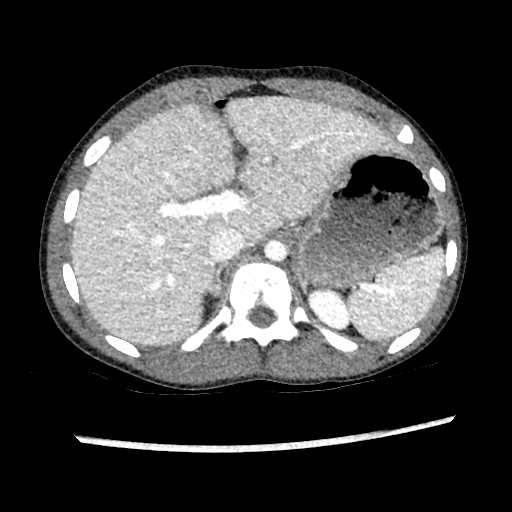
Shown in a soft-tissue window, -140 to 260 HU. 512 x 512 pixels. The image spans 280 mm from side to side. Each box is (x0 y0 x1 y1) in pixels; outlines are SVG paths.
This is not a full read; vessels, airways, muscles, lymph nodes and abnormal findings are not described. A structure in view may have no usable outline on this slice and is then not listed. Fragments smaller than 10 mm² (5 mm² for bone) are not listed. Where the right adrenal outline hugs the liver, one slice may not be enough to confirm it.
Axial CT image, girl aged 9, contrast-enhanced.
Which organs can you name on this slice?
Liver, large intestine, right adrenal gland, spinal canal, stomach, left adrenal gland, left kidney and spleen.
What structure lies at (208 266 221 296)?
Right adrenal gland.
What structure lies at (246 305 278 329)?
Spinal canal.
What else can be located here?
Liver: outline M264 96L312 100L359 114L389 133L413 156L386 150L367 151L355 156L307 216L287 220L251 243H247L234 227L218 228L208 241L207 249L214 271L203 293V310L194 330L184 339L167 345L141 344L119 337L89 311L72 259L76 214L93 168L120 137L160 112L201 103L224 117L227 105L233 100Z
Large intestine: (207 97 230 114)
Stomach: outline M373 152L402 155L419 166L439 202L444 219L443 231L425 250L382 267L368 279H360L344 288L318 285L300 268L298 246L318 217L337 178L355 159Z
Left adrenal gland: (297 272 306 294)
Left kidney: (308 289 349 329)
Spleen: outline M436 246L443 249L444 263L439 287L427 312L410 327L392 337L369 340L361 335L351 320L346 304L348 295L358 288H371L377 274L387 266Z
Bones: outline M64 264H68L74 273L78 286L79 300L77 302L69 294L63 280L62 268Z; (63 190 79 222); outline M105 136L110 141L107 149L93 163L86 165L84 163V156L87 150L92 144Z; outline M107 335L114 336L130 343L137 350L139 355L136 357L130 356L116 349L106 340L105 337Z; outline M250 263H268L285 273L291 292L289 320L297 334L288 340L274 338L265 345L253 337L228 341L221 334L228 326L223 321L195 349L183 350L181 347L185 341L207 325L223 306L230 310L232 318L234 316L235 311L229 299L231 283L240 266Z with a hole M257 301L268 305L278 316L269 327H256L246 318L248 310Z; (293 307 308 321); outline M321 328L328 329L350 340L356 344L357 347L352 351H343L338 349L326 339V337L320 330Z; outline M414 328H418L420 331L417 337L411 343L396 352L390 353L388 351L390 345L397 337Z; (397 125 413 143); (429 168 445 191); (445 240 457 275)
Skin surface: outline M187 65L234 68L323 66L341 70L390 99L432 139L449 165L460 193L467 232V255L453 311L439 333L422 350L395 367L356 381L318 385L247 381L188 391L155 385L110 367L82 351L60 330L46 304L39 272L42 220L54 180L75 145L114 103L157 74Z